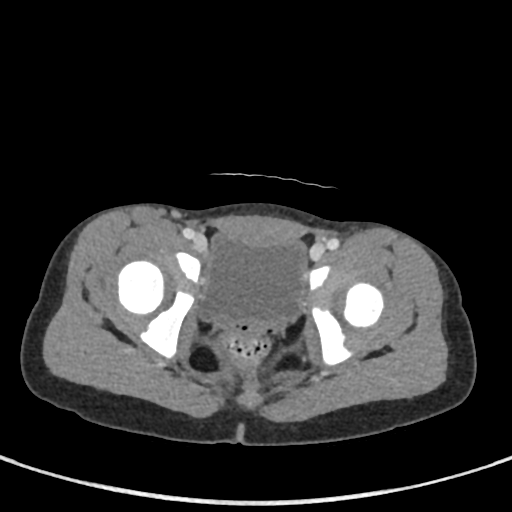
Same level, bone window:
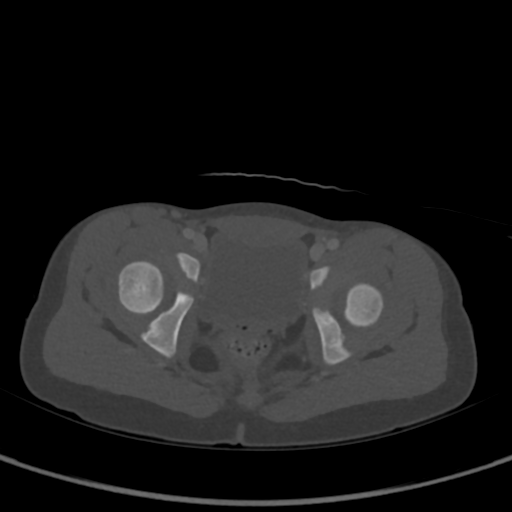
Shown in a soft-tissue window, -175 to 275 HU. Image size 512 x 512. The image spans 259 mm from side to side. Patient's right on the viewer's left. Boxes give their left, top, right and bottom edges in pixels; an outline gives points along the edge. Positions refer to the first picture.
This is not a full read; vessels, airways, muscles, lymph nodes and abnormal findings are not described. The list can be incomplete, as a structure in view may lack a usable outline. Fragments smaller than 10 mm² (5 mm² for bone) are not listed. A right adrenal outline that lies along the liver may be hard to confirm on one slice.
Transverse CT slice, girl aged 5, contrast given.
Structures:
The right femoral head is at left=118, top=261, right=163, bottom=313; 5.3 cm². The urinary bladder is at outline (216, 232) (258, 242) (305, 241) (306, 287) (301, 310) (295, 318) (286, 322) (264, 322) (201, 312) (211, 239); 20.9 cm². The rectum is at left=216, top=330, right=272, bottom=371; 4.2 cm². The uterus and cervix are at left=228, top=320, right=281, bottom=335; 1.5 cm². Left femoral head: left=343, top=282, right=383, bottom=327; 3.8 cm². Other bones: outline (179, 292) (188, 294) (193, 300) (181, 322) (177, 335) (175, 351) (168, 357) (147, 344) (142, 339) (141, 335) (148, 328) (151, 321) (172, 306) (176, 295); left=177, top=252, right=199, bottom=280; left=310, top=267, right=328, bottom=288; outline (315, 308) (327, 311) (338, 323) (343, 335) (343, 345) (349, 352) (348, 357) (342, 361) (329, 364) (324, 360) (320, 334) (312, 313). Skin surface: outline (144, 203) (193, 209) (240, 203) (278, 204) (333, 220) (384, 224) (419, 240) (443, 259) (459, 286) (475, 346) (475, 377) (469, 393) (457, 406) (441, 415) (376, 437) (279, 449) (173, 443) (96, 425) (44, 401) (24, 379) (20, 351) (26, 321) (54, 251) (74, 227) (93, 214) (116, 206).